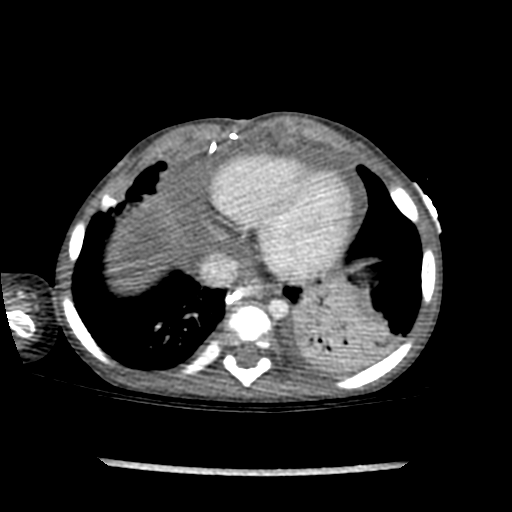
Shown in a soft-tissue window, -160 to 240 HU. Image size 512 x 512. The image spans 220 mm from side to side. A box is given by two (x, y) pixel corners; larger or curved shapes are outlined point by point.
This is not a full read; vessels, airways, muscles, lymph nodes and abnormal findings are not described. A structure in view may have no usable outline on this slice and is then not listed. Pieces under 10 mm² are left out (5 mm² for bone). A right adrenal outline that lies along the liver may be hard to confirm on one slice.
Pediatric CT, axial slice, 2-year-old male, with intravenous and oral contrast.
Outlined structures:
Spinal canal: (233, 343)-(259, 365)
Right lung: outline (99, 214) (107, 215) (112, 222) (102, 240) (98, 270) (101, 287) (109, 298) (136, 300) (152, 294) (178, 274) (190, 278) (200, 291) (207, 289) (222, 293) (221, 316) (214, 320) (213, 328) (183, 360) (169, 367) (131, 367) (99, 345) (82, 320) (72, 290) (73, 278) (86, 231) (91, 220) with a hole (193, 309) (200, 313) (199, 327) (192, 318) (180, 318); (130, 164)-(161, 193); 20.2 cm²
Left lung: outline (362, 167) (382, 182) (393, 204) (415, 227) (419, 237) (421, 296) (415, 318) (406, 332) (395, 332) (386, 314) (375, 305) (374, 293) (382, 281) (378, 265) (383, 258) (369, 252) (356, 256) (351, 254) (369, 208) (368, 192) (359, 173); 11.5 cm²
Heart: outline (256, 148) (321, 160) (336, 166) (347, 177) (350, 198) (347, 235) (334, 262) (314, 278) (292, 282) (274, 275) (260, 257) (256, 230) (230, 220) (208, 200) (206, 182) (217, 162) (233, 152); 25.2 cm²
Esophagus: outline (250, 277) (260, 277) (263, 280) (263, 290) (261, 298) (242, 298) (236, 303) (228, 305) (225, 301) (226, 293) (236, 283); 1.4 cm²
Bones: (7, 310)-(34, 338); outline (66, 299) (71, 302) (78, 317) (93, 342) (105, 358) (105, 360) (102, 360) (94, 355) (74, 333) (65, 314) (63, 303); (69, 224)-(83, 259); (102, 195)-(115, 206); (186, 343)-(218, 372); outline (228, 355) (233, 357) (235, 360) (235, 364) (239, 368) (254, 368) (262, 358) (266, 358) (269, 360) (270, 365) (265, 371) (262, 372) (248, 385) (245, 385) (226, 368) (223, 361); outline (246, 306) (253, 306) (258, 308) (266, 315) (269, 320) (269, 328) (265, 332) (263, 332) (259, 338) (260, 340) (267, 340) (269, 343) (267, 347) (261, 347) (257, 345) (254, 340) (252, 341) (248, 339) (242, 339) (238, 335) (238, 333) (229, 325) (229, 321) (232, 315) (235, 314) (240, 308); outline (405, 344) (410, 345) (405, 355) (391, 369) (376, 379) (352, 388) (342, 387) (338, 384) (376, 364); (391, 188)-(417, 220); outline (428, 251) (433, 256) (435, 273) (433, 290) (429, 300) (427, 301) (424, 297) (422, 290) (422, 266) (424, 255)
Skin surface: outline (270, 112) (311, 114) (354, 130) (376, 146) (429, 199) (439, 228) (441, 293) (435, 321) (415, 360) (386, 389) (365, 400) (176, 400) (126, 393) (102, 381) (74, 352) (61, 330) (44, 357) (26, 363) (6, 326) (2, 275) (34, 274) (52, 285) (60, 251) (84, 203) (98, 183) (145, 138) (192, 120) (246, 118)